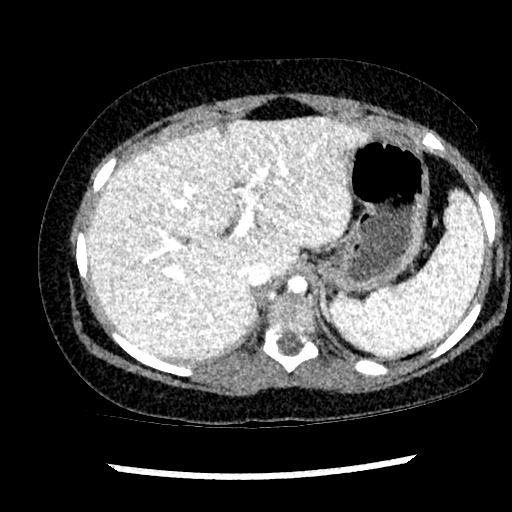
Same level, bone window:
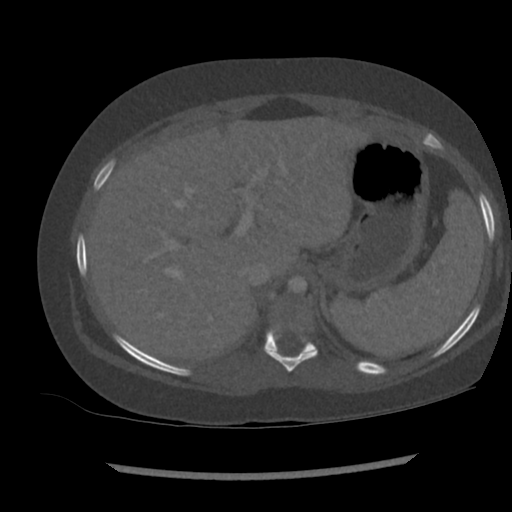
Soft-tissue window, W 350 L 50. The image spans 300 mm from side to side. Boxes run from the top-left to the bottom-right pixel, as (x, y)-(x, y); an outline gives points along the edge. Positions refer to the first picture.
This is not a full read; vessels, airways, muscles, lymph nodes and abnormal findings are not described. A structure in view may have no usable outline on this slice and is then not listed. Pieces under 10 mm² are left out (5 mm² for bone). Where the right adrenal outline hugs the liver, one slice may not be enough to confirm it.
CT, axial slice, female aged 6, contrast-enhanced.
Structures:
- Liver: outline (309, 117) (343, 120) (363, 128) (370, 135) (354, 146) (346, 157) (351, 212) (342, 233) (326, 245) (299, 249) (284, 273) (257, 286) (252, 292) (255, 315) (251, 325) (223, 352) (200, 361) (184, 362) (154, 355) (129, 341) (112, 322) (99, 299) (88, 258) (90, 222) (109, 180) (143, 152) (176, 138) (233, 121) (281, 121)
- Spinal canal: outline (286, 330) (294, 330) (303, 339) (303, 346) (294, 355) (282, 354) (276, 344) (277, 338) (281, 333)
- Pancreas: outline (338, 250) (341, 250) (343, 252) (343, 257) (335, 282) (333, 285) (331, 285) (325, 281) (321, 276) (318, 267) (320, 262) (324, 258)
- Left adrenal gland: (319, 285)-(330, 322)
- Spleen: outline (456, 187) (467, 192) (475, 203) (484, 242) (479, 284) (466, 311) (443, 338) (409, 355) (382, 358) (355, 347) (334, 327) (330, 301) (334, 298) (361, 299) (380, 288) (412, 277) (427, 262) (447, 231) (444, 212) (448, 194)
- Stomach: outline (374, 135) (402, 140) (420, 151) (425, 159) (429, 195) (423, 239) (413, 261) (396, 278) (368, 292) (347, 292) (335, 287) (345, 254) (341, 244) (361, 212) (361, 206) (350, 189) (348, 155)
- Skeleton: outline (80, 234) (83, 235) (86, 241) (87, 270) (85, 276) (83, 276) (80, 273) (76, 260) (76, 245) (78, 236); outline (112, 159) (115, 161) (115, 163) (109, 177) (98, 190) (95, 190) (94, 180) (98, 172) (105, 164); outline (115, 333) (126, 339) (138, 349) (153, 355) (166, 363) (178, 367) (188, 367) (191, 372) (190, 374) (178, 375) (167, 371) (163, 371) (141, 362) (129, 354) (116, 341) (113, 336); outline (277, 324) (279, 325) (279, 329) (275, 332) (278, 336) (275, 342) (278, 349) (277, 350) (280, 354) (284, 356) (296, 356) (302, 350) (306, 342) (311, 342) (315, 346) (317, 354) (314, 357) (311, 357) (300, 362) (291, 371) (288, 371) (277, 360) (267, 354) (263, 349) (266, 340) (266, 333); outline (363, 360) (379, 364) (386, 371) (382, 374) (377, 375) (366, 374) (361, 372) (356, 368) (356, 364); (423, 133)-(443, 149); outline (476, 305) (479, 305) (479, 311) (470, 328) (450, 348) (439, 355) (432, 357) (437, 349) (452, 334); outline (480, 193) (482, 193) (490, 203) (494, 215) (495, 231) (493, 239) (491, 241) (488, 238) (483, 218) (481, 215) (478, 200)
- Outer skin contour: outline (257, 58) (342, 58) (385, 66) (441, 92) (477, 129) (510, 213) (511, 272) (510, 299) (497, 338) (481, 374) (468, 388) (416, 407) (355, 419) (204, 427) (140, 415) (115, 405) (94, 390) (63, 354) (42, 304) (38, 241) (48, 198) (70, 152) (99, 114) (138, 84) (193, 64)